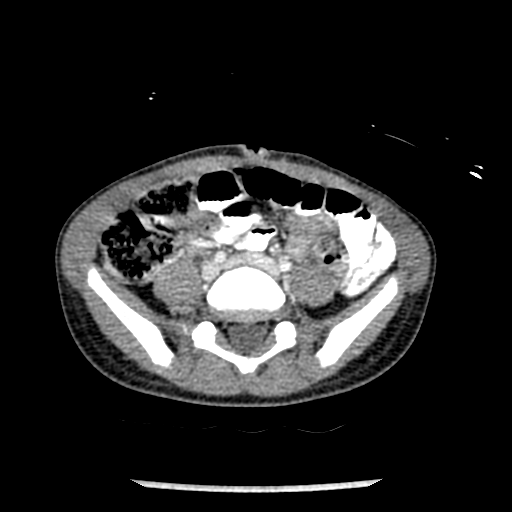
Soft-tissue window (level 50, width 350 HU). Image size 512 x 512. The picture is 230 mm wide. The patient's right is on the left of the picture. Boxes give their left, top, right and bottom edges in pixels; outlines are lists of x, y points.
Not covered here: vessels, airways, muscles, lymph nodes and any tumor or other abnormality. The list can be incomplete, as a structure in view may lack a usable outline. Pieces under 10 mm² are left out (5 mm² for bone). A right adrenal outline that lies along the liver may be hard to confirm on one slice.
CT, axial slice, girl aged 6, with intravenous and oral contrast.
Anatomy:
- Small bowel: outline (239, 166) (265, 166) (311, 182) (334, 186) (356, 196) (376, 213) (391, 239) (395, 258) (390, 269) (376, 285) (362, 294) (346, 299) (339, 297) (335, 291) (335, 275) (347, 268) (350, 258) (342, 243) (332, 235) (322, 236) (315, 242) (315, 258) (308, 265) (287, 255) (252, 250) (224, 250) (200, 263) (187, 263) (181, 252) (184, 228) (196, 203) (194, 180) (208, 172); area 32.9 cm²
- Large bowel: outline (172, 180) (187, 180) (193, 190) (193, 208) (183, 225) (175, 261) (147, 283) (116, 281) (104, 271) (99, 260) (98, 238) (101, 231) (132, 200) (154, 186); left=313, top=235, right=348, bottom=273; area 15.9 cm²
- Bone: outline (92, 269) (95, 269) (108, 288) (121, 301) (151, 322) (158, 329) (163, 342) (172, 353) (170, 362) (167, 365) (161, 365) (152, 361) (137, 338) (88, 284) (88, 273); outline (204, 321) (208, 321) (214, 326) (216, 330) (214, 334) (214, 343) (218, 347) (227, 352) (248, 359) (261, 357) (277, 343) (274, 329) (283, 321) (288, 321) (293, 325) (296, 333) (294, 338) (295, 343) (260, 362) (253, 371) (243, 373) (231, 361) (194, 345) (192, 332); outline (245, 266) (267, 274) (277, 284) (284, 294) (283, 303) (279, 307) (275, 309) (263, 307) (250, 307) (247, 309) (222, 307) (218, 309) (208, 302) (207, 294) (219, 277) (228, 271); outline (391, 278) (393, 278) (396, 283) (397, 291) (395, 295) (353, 339) (333, 363) (323, 366) (317, 353) (323, 347) (333, 328) (365, 306) (378, 294)
- Body surface (skin): outline (217, 145) (240, 145) (309, 156) (382, 192) (425, 227) (436, 259) (431, 294) (415, 338) (389, 369) (357, 388) (308, 402) (259, 408) (217, 407) (132, 390) (105, 376) (84, 356) (66, 323) (56, 280) (56, 245) (65, 222) (82, 202) (113, 181) (170, 156)